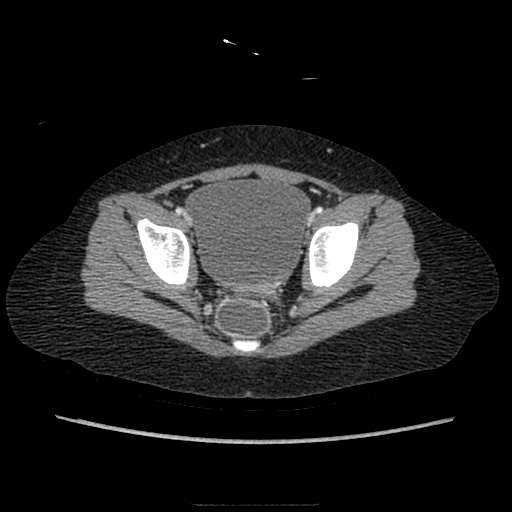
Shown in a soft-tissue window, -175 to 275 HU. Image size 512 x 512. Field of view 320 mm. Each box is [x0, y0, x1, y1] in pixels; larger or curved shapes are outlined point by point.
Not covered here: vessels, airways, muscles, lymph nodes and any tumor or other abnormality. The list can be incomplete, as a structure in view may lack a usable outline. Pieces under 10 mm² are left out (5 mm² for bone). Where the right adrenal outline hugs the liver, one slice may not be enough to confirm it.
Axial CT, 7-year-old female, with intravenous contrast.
On this slice:
Urinary bladder at outline 248,179 293,186 310,202 297,262 284,281 267,288 237,287 212,278 203,267 194,225 185,206 187,197 202,186. Rectum at [215, 298, 270, 338]. The skeleton is at [137, 218, 189, 284]; [234, 341, 258, 351]; [309, 222, 358, 286]. The outer skin contour is at outline 231,125 293,128 364,154 386,168 415,200 470,234 482,246 497,273 497,298 450,360 434,369 306,397 218,398 99,375 34,351 18,338 6,307 10,278 27,251 68,216 86,189 120,164 158,146 195,132.